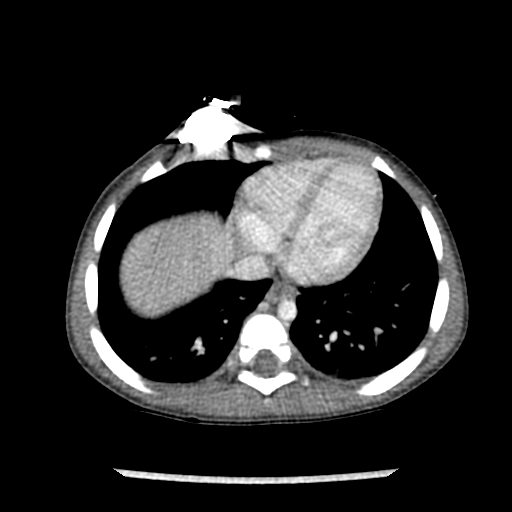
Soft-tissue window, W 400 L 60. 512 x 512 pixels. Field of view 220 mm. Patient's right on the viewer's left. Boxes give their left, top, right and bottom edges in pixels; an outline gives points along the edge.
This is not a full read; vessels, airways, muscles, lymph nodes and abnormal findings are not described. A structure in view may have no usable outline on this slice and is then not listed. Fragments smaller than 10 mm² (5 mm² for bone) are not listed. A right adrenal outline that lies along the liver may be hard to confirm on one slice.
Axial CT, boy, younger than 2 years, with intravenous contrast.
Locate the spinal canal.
At left=255, top=351, right=277, bottom=376.
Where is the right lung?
Outline (230, 160) (256, 164) (257, 168) (239, 183) (225, 209) (189, 208) (154, 219) (134, 231) (119, 255) (116, 267) (118, 293) (123, 306) (133, 317) (144, 322) (156, 322) (208, 295) (222, 282) (267, 281) (269, 285) (256, 305) (242, 317) (235, 341) (215, 368) (176, 379) (150, 377) (135, 369) (115, 351) (100, 322) (99, 264) (110, 226) (127, 198) (150, 180) (190, 162) with a hole (198, 335) (206, 348) (198, 356) (191, 350).
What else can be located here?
Liver: outline (201, 213) (210, 214) (231, 230) (235, 254) (229, 267) (220, 278) (174, 307) (153, 315) (136, 311) (128, 302) (121, 282) (122, 265) (130, 244) (140, 232) (151, 226)
Heart: outline (334, 156) (361, 161) (378, 173) (382, 205) (375, 234) (357, 265) (340, 280) (310, 285) (286, 279) (262, 263) (236, 233) (232, 222) (234, 194) (242, 182) (268, 164)
Esophagus: left=267, top=282, right=291, bottom=303
Left lung: outline (382, 175) (393, 180) (414, 205) (433, 252) (437, 280) (427, 326) (417, 344) (387, 368) (353, 372) (335, 365) (316, 365) (307, 359) (290, 334) (299, 313) (298, 299) (309, 294) (325, 303) (327, 291) (346, 279) (363, 261) (380, 228) (384, 205) with a hole (333, 328) (339, 331) (339, 336) (327, 353) (323, 349) (324, 340) (319, 336) (326, 335)
Skeleton: left=84, top=263, right=97, bottom=312; outline (92, 328) (95, 328) (103, 336) (114, 353) (137, 374) (140, 381) (149, 390) (148, 392) (142, 391) (126, 383) (107, 366) (99, 356) (93, 344) (90, 334); left=94, top=204, right=114, bottom=250; left=142, top=162, right=165, bottom=180; outline (243, 371) (250, 372) (255, 376) (262, 378) (273, 378) (281, 372) (291, 373) (295, 377) (291, 381) (282, 384) (268, 394) (265, 394) (238, 378) (238, 376); left=239, top=314, right=290, bottom=362; left=255, top=146, right=270, bottom=157; outline (422, 348) (425, 349) (425, 352) (418, 364) (395, 385) (378, 394) (366, 395) (359, 393) (359, 390) (363, 386) (368, 384) (383, 373) (397, 366); left=372, top=157, right=393, bottom=176; left=422, top=206, right=442, bottom=259; outline (444, 279) (447, 283) (449, 292) (447, 309) (441, 325) (436, 331) (434, 331) (430, 325) (430, 319) (438, 285)
Outer skin contour: outline (217, 101) (230, 103) (243, 122) (255, 130) (321, 129) (369, 140) (399, 159) (429, 191) (447, 222) (459, 255) (467, 291) (468, 319) (455, 353) (422, 384) (388, 405) (360, 415) (305, 423) (218, 425) (150, 413) (107, 389) (80, 364) (66, 332) (66, 293) (76, 246) (92, 208) (119, 174) (196, 110)